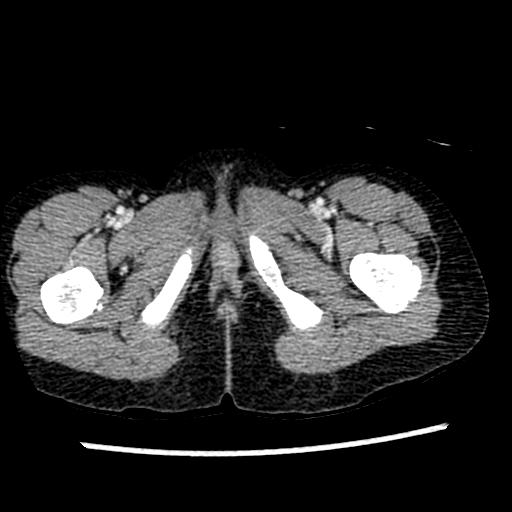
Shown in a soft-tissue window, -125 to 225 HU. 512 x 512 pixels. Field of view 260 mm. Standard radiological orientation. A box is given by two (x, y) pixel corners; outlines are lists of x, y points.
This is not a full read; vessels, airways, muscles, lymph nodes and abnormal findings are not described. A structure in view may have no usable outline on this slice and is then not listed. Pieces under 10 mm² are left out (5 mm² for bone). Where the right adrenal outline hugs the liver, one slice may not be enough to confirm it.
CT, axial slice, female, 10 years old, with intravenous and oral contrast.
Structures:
[{"structure": "upper right femur", "location": ["outline (76, 267) (86, 268) (103, 292) (96, 300) (96, 305) (91, 313) (72, 322) (57, 323) (50, 318) (45, 310) (41, 296) (42, 286) (50, 278)"]},
{"structure": "upper left femur", "location": ["outline (366, 253) (403, 255) (420, 272) (421, 279) (417, 293) (400, 311) (393, 313) (386, 311) (352, 280) (350, 265) (353, 259) (359, 254)"]},
{"structure": "remaining bones", "location": ["outline (185, 254) (188, 255) (191, 261) (190, 270) (166, 316) (161, 321) (156, 323) (146, 322) (143, 319) (142, 313) (161, 291) (174, 266) (178, 260)", "outline (253, 236) (267, 246) (277, 265) (283, 284) (288, 289) (308, 299) (322, 312) (317, 323) (302, 329) (292, 322) (282, 302) (266, 283) (254, 264) (250, 250) (250, 239)"]},
{"structure": "body surface (skin)", "location": ["outline (213, 148) (252, 150) (292, 173) (309, 172) (332, 164) (367, 163) (396, 168) (420, 180) (451, 212) (481, 270) (487, 290) (488, 318) (477, 344) (457, 363) (386, 389) (350, 409) (321, 415) (254, 414) (228, 404) (180, 413) (141, 410) (97, 413) (45, 394) (32, 379) (22, 359) (1, 300) (1, 213) (7, 204) (28, 185) (61, 173) (119, 170) (150, 182) (160, 182) (187, 157)"]}]